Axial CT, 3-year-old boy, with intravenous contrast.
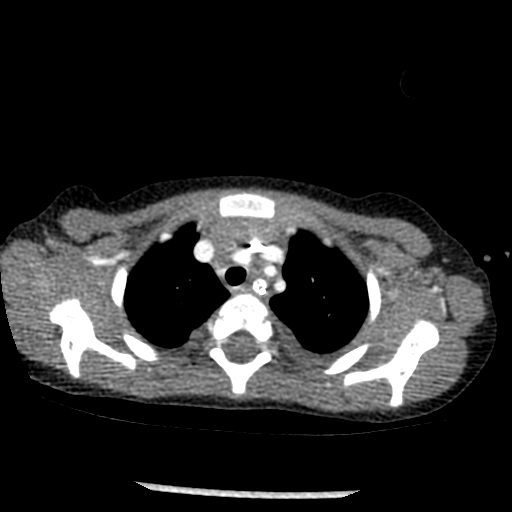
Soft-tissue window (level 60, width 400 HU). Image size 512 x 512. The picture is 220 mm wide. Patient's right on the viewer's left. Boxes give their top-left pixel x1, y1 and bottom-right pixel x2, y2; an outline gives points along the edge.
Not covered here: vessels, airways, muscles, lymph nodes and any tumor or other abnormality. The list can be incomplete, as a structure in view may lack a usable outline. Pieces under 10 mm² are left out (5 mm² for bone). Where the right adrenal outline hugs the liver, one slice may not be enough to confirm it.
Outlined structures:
| Organ or tissue | Where |
|---|---|
| Right lung | outline [190, 225, 197, 236, 191, 248, 193, 259, 211, 269, 227, 296, 188, 333, 184, 341, 169, 347, 152, 341, 133, 324, 126, 309, 126, 287, 131, 274, 153, 248, 171, 241] |
| Thymus | x1=210 y1=220 x2=283 y2=240 |
| Spinal canal | x1=226 y1=330 x2=255 y2=359 |
| Esophagus | x1=247 y1=273 x2=270 y2=296 |
| Left lung | outline [301, 232, 312, 236, 323, 247, 338, 252, 350, 264, 367, 294, 367, 309, 357, 330, 346, 342, 330, 351, 305, 347, 270, 304, 288, 286, 283, 274, 284, 264, 292, 239] |
| Skeleton | outline [72, 299, 76, 299, 79, 302, 80, 307, 89, 318, 95, 337, 113, 350, 130, 355, 135, 360, 133, 369, 103, 353, 86, 348, 81, 353, 78, 363, 79, 375, 75, 376, 70, 372, 60, 346, 63, 329, 59, 324, 54, 323, 50, 319, 50, 312, 56, 305]; x1=111 y1=268 x2=126 y2=305; x1=124 y1=334 x2=156 y2=360; x1=160 y1=232 x2=169 y2=240; outline [213, 348, 220, 348, 225, 358, 229, 362, 235, 364, 246, 364, 252, 361, 258, 354, 265, 350, 269, 353, 270, 359, 262, 364, 247, 379, 245, 382, 244, 391, 242, 393, 235, 393, 232, 389, 232, 381, 230, 377, 225, 370, 210, 355, 210, 351]; x1=211 y1=294 x2=271 y2=342; x1=220 y1=194 x2=274 y2=217; x1=323 y1=237 x2=332 y2=245; x1=325 y1=344 x2=367 y2=374; outline [420, 320, 429, 322, 435, 327, 438, 341, 432, 348, 426, 350, 420, 356, 415, 369, 403, 386, 401, 402, 399, 404, 390, 404, 392, 386, 385, 377, 348, 385, 344, 384, 344, 378, 349, 373, 367, 371, 389, 362, 404, 338]; x1=367 y1=272 x2=380 y2=319 |
| Outer skin contour | outline [210, 175, 280, 177, 349, 194, 392, 193, 423, 208, 468, 251, 483, 270, 489, 285, 495, 313, 495, 338, 489, 356, 475, 378, 453, 400, 432, 413, 379, 424, 282, 411, 221, 410, 83, 397, 57, 391, 37, 380, 20, 354, 1, 305, 4, 301, 0, 282, 1, 237, 70, 188, 86, 188, 114, 197, 158, 181] |